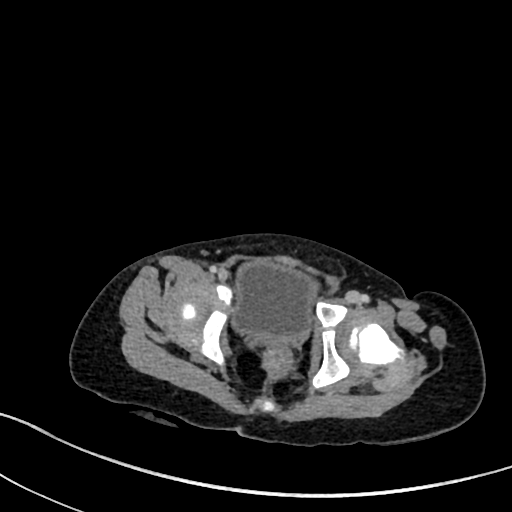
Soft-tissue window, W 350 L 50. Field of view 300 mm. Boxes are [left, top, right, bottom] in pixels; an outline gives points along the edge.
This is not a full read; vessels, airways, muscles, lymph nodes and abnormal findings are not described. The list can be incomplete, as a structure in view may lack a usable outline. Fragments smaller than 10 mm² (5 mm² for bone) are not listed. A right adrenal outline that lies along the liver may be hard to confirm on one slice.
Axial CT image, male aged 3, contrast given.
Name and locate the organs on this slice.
| Organ or tissue | Where |
|---|---|
| Urinary bladder | outline 252,261 286,266 318,281 310,312 310,326 302,339 269,339 248,335 233,328 237,270 242,264 |
| Rectum | outline 271,343 286,345 291,349 293,353 293,364 290,373 284,379 275,382 267,381 265,379 268,374 261,364 262,352 |
| Right femoral head | [182, 303, 196, 319] |
| Left femoral head | outline 371,322 379,324 384,329 388,337 396,345 403,348 404,356 402,359 396,359 386,364 365,363 359,358 358,353 349,347 349,339 353,329 357,326 |
| Other bones | outline 216,311 222,313 225,316 225,320 221,327 218,337 218,344 222,357 222,360 220,362 208,357 202,350 204,342 204,327 211,315; [217, 286, 230, 302]; outline 321,302 341,306 346,310 343,318 330,329 334,333 333,346 335,351 346,364 348,372 344,377 332,383 318,387 314,385 313,380 324,360 323,334 328,329 323,325 316,311 317,305 |
| Skin surface | outline 261,232 299,236 340,248 391,278 409,299 419,292 435,292 460,306 473,324 485,368 483,397 474,413 460,426 420,441 381,446 295,447 193,427 152,405 100,398 75,382 69,366 72,339 93,300 116,274 133,262 167,248 196,240 213,241 |